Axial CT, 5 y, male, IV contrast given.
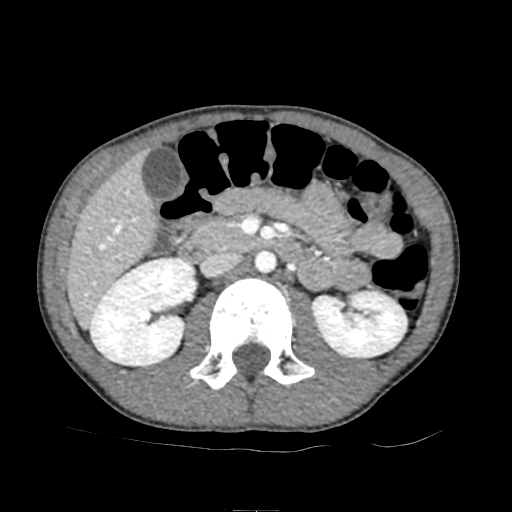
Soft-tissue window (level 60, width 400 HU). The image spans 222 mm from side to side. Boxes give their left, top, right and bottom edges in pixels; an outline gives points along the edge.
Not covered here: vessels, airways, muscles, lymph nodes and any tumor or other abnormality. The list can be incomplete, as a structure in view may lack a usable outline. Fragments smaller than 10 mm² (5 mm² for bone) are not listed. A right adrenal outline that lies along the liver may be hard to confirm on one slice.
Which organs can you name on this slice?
Vertebral canal, liver, gallbladder, pancreas, duodenum, small bowel, large bowel, right kidney and left kidney.
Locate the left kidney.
Outline (363, 290) (377, 290) (397, 302) (407, 316) (407, 329) (393, 349) (368, 357) (349, 358) (340, 355) (325, 342) (314, 320) (312, 304) (322, 295) (341, 300) (345, 303) (340, 309) (343, 318) (355, 326) (373, 317) (377, 312) (371, 307) (360, 311) (348, 302) (347, 295); area 8.7 cm².
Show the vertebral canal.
Outline (246, 344) (258, 344) (266, 348) (269, 353) (269, 359) (266, 365) (260, 371) (252, 375) (241, 371) (237, 367) (232, 358) (233, 354) (239, 348).
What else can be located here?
Liver: outline (144, 149) (146, 153) (139, 175) (142, 189) (155, 214) (155, 233) (147, 250) (99, 298) (84, 329) (72, 311) (67, 289) (76, 224) (105, 180); area 16.2 cm²
Gallbladder: outline (158, 146) (168, 146) (174, 151) (179, 160) (182, 171) (181, 184) (178, 191) (172, 197) (165, 200) (154, 200) (148, 196) (144, 189) (141, 175) (142, 167) (148, 153); area 3.4 cm²
Pancreas: outline (216, 220) (228, 222) (242, 233) (255, 236) (266, 241) (269, 245) (268, 248) (254, 251) (239, 251) (231, 249) (212, 251) (207, 244) (196, 239) (191, 239) (193, 232) (198, 227); area 2.9 cm²
Duodenum: left=180, top=241, right=209, bottom=263; left=274, top=240, right=303, bottom=261; area 2.0 cm²
Small bowel: outline (314, 182) (349, 193) (343, 211) (355, 225) (364, 226) (377, 221) (402, 239) (400, 249) (390, 257) (363, 249) (354, 249) (349, 254) (369, 270) (369, 279) (362, 287) (347, 291) (330, 287) (321, 292) (306, 289) (297, 271) (306, 254) (311, 252) (324, 262) (332, 257) (297, 225) (257, 211) (248, 213) (240, 222) (214, 217) (214, 199) (230, 190) (267, 186) (297, 197); area 16.8 cm²
Large bowel: outline (241, 118) (307, 128) (318, 133) (328, 144) (339, 143) (361, 157) (374, 158) (399, 185) (415, 227) (402, 236) (379, 219) (355, 223) (345, 209) (346, 202) (354, 193) (352, 183) (329, 179) (316, 168) (311, 181) (303, 189) (287, 189) (263, 181) (217, 193) (212, 198) (214, 213) (207, 221) (178, 235) (173, 241) (173, 252) (148, 256) (158, 230) (158, 217) (151, 201) (162, 203) (172, 200) (182, 187) (184, 170) (175, 147) (177, 141) (191, 130); outline (413, 242) (419, 242) (426, 247) (429, 265) (423, 295) (415, 309) (410, 312) (396, 298) (374, 285) (369, 265) (353, 257) (352, 254) (354, 252) (368, 252) (380, 259) (393, 259) (406, 245); area 35.5 cm²
Right kidney: outline (165, 258) (179, 258) (194, 270) (189, 283) (176, 296) (156, 301) (150, 306) (148, 324) (161, 315) (174, 315) (183, 320) (183, 334) (177, 350) (169, 358) (152, 365) (130, 366) (111, 361) (98, 351) (90, 334) (96, 307) (125, 274) (142, 264); area 14.4 cm²
Bone: outline (245, 279) (262, 280) (284, 297) (292, 320) (291, 351) (298, 360) (313, 368) (312, 375) (293, 383) (280, 383) (264, 373) (271, 357) (269, 348) (253, 340) (244, 341) (233, 349) (231, 357) (236, 372) (221, 387) (215, 389) (205, 380) (191, 376) (190, 371) (209, 352) (210, 320) (220, 296) (230, 286)
Body surface (skin): outline (212, 106) (297, 107) (343, 118) (418, 162) (436, 180) (450, 204) (458, 235) (459, 277) (445, 328) (428, 355) (408, 375) (365, 412) (345, 424) (311, 433) (182, 432) (151, 427) (123, 415) (97, 395) (67, 363) (46, 328) (37, 295) (37, 256) (46, 215) (65, 178) (86, 155) (125, 132) (164, 116)